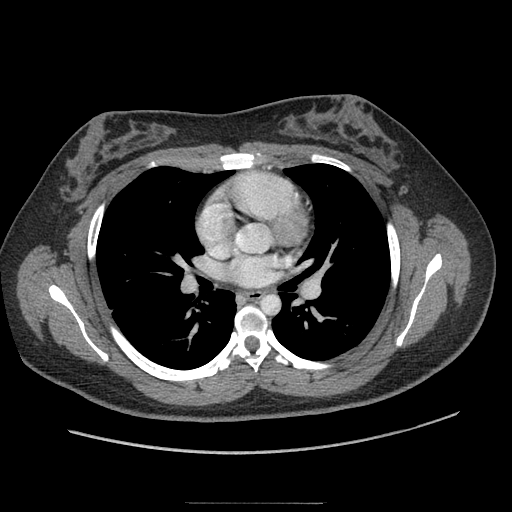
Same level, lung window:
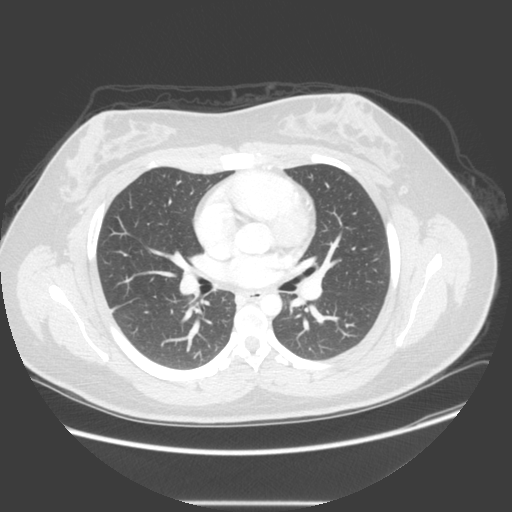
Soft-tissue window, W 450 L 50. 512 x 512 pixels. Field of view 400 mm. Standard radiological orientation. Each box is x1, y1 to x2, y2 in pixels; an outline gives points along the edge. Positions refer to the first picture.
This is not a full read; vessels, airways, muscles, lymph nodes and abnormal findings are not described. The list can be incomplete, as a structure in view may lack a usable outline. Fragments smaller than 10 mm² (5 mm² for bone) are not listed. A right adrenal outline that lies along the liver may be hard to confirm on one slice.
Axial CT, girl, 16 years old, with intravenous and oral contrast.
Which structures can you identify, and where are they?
Spinal canal: outline [248, 337, 255, 337, 258, 339, 259, 346, 256, 349, 250, 350, 245, 346, 244, 343]. Right lung: outline [160, 166, 193, 174, 230, 173, 212, 186, 195, 208, 193, 229, 202, 252, 188, 260, 178, 251, 166, 256, 183, 271, 179, 290, 192, 295, 192, 302, 200, 295, 198, 281, 204, 278, 211, 283, 214, 292, 227, 290, 232, 293, 235, 303, 233, 326, 227, 342, 208, 361, 188, 369, 153, 361, 130, 342, 112, 315, 115, 309, 108, 306, 96, 263, 98, 236, 111, 202, 141, 174] with a hole [153, 249, 161, 251, 164, 255, 155, 254] with a hole [151, 271, 169, 271, 173, 275, 151, 274] with a hole [200, 299, 209, 303, 200, 304, 202, 312, 193, 312, 185, 320, 183, 316, 188, 307] with a hole [196, 320, 200, 327, 189, 350, 186, 340, 171, 340, 184, 337]. Left lung: outline [305, 164, 334, 166, 363, 187, 381, 215, 389, 251, 389, 285, 371, 328, 357, 344, 327, 359, 307, 359, 297, 355, 278, 340, 272, 327, 272, 321, 282, 309, 279, 288, 311, 266, 315, 270, 289, 293, 295, 295, 289, 302, 289, 311, 320, 296, 322, 279, 335, 263, 331, 258, 340, 240, 338, 236, 329, 244, 319, 266, 314, 257, 303, 258, 316, 229, 316, 213, 307, 191, 285, 170] with a hole [310, 304, 323, 315, 335, 315, 337, 319, 317, 322, 303, 309] with a hole [305, 319, 308, 321, 307, 330, 303, 329]. Heart: outline [252, 169, 272, 171, 295, 182, 309, 198, 313, 213, 311, 238, 297, 260, 278, 273, 257, 278, 234, 275, 219, 267, 207, 255, 195, 228, 198, 207, 210, 190, 226, 178]. The esophagus is at outline [249, 290, 262, 291, 263, 295, 260, 299, 248, 300, 246, 299, 244, 294, 246, 291]. Right breast: outline [132, 110, 197, 114, 208, 122, 209, 133, 204, 140, 193, 145, 155, 149, 124, 161, 107, 172, 66, 217, 46, 217, 38, 204, 38, 189, 46, 168, 61, 146, 92, 118, 106, 112]. Left breast at outline [332, 94, 364, 98, 408, 130, 425, 150, 423, 174, 416, 180, 405, 181, 339, 149, 263, 137, 254, 128, 256, 115, 265, 104, 293, 97]. Bones: outline [52, 285, 58, 287, 64, 293, 74, 311, 82, 321, 86, 335, 97, 348, 107, 355, 106, 360, 104, 360, 88, 343, 80, 329, 75, 316, 69, 308, 51, 297, 49, 288]; outline [101, 206, 103, 206, 103, 210, 95, 242, 95, 250, 94, 253, 91, 256, 89, 256, 89, 226, 94, 214]; outline [244, 307, 259, 310, 264, 319, 254, 311, 250, 311, 241, 319, 243, 327, 260, 331, 265, 324, 265, 331, 270, 330, 276, 340, 288, 351, 299, 358, 322, 364, 324, 367, 320, 369, 297, 368, 289, 360, 287, 363, 278, 361, 276, 358, 281, 354, 271, 345, 256, 371, 246, 361, 248, 356, 242, 357, 235, 354, 232, 348, 226, 356, 229, 361, 227, 367, 218, 368, 211, 376, 192, 380, 162, 379, 143, 370, 130, 359, 113, 335, 113, 331, 116, 330, 137, 352, 155, 364, 173, 370, 193, 370, 211, 361, 227, 345, 232, 333, 238, 332, 235, 326, 235, 317] with a hole [248, 335, 254, 335, 260, 340, 260, 347, 256, 351, 259, 356, 256, 358, 249, 357, 249, 352, 244, 347, 244, 339]; x1=149 y1=161 x2=156 y2=167; outline [234, 153, 251, 154, 253, 156, 253, 159, 251, 161, 252, 164, 248, 168, 225, 169, 223, 167, 224, 163, 220, 158, 222, 156]; outline [315, 153, 323, 156, 329, 156, 331, 158, 338, 160, 345, 164, 349, 169, 344, 169, 337, 165, 327, 162, 314, 161, 312, 160, 312, 156]; outline [389, 225, 395, 231, 400, 254, 399, 273, 395, 284, 391, 269, 390, 246, 388, 240]; outline [424, 284, 426, 290, 424, 293, 425, 295, 421, 297, 417, 304, 414, 318, 403, 337, 402, 343, 400, 345, 397, 345, 396, 340, 408, 324, 413, 302]; outline [437, 254, 439, 254, 441, 257, 441, 266, 426, 281, 426, 268]. The skin surface is at outline [321, 94, 359, 96, 383, 110, 422, 143, 479, 211, 493, 244, 495, 278, 483, 321, 458, 356, 417, 385, 368, 405, 317, 415, 213, 422, 166, 421, 127, 415, 98, 405, 46, 379, 27, 365, 14, 338, 2, 296, 1, 238, 52, 159, 80, 127, 105, 112, 172, 110, 225, 114, 287, 98].